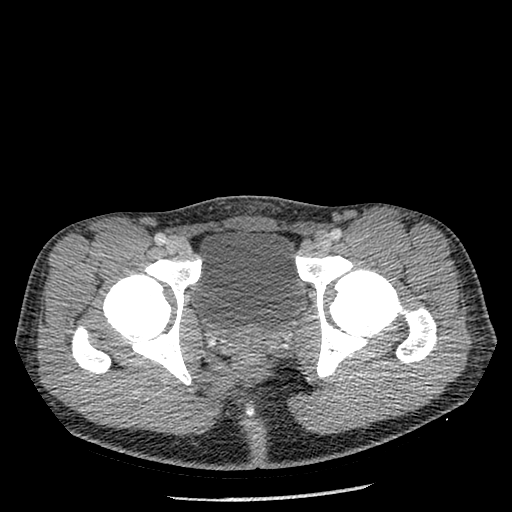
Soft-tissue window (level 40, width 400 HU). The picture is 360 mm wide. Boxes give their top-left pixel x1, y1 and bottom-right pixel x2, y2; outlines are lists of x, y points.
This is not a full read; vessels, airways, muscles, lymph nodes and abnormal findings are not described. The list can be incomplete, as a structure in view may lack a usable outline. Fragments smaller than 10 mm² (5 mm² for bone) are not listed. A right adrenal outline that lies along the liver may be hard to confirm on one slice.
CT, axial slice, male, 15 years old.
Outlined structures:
[{"structure": "urinary bladder", "location": ["outline [221, 233, 274, 234, 290, 242, 297, 274, 305, 291, 305, 304, 289, 325, 274, 331, 228, 332, 213, 328, 199, 318, 192, 294, 201, 276, 202, 243, 208, 236]"], "area": "about 47.3 cm² on this slice"},
{"structure": "rectum", "location": ["x1=229 y1=348 x2=266 y2=374"], "area": "about 3.8 cm² on this slice"},
{"structure": "right femoral head", "location": ["outline [79, 328, 84, 328, 86, 330, 86, 339, 90, 346, 106, 354, 109, 357, 110, 363, 105, 371, 96, 372, 86, 369, 76, 360, 72, 352, 72, 340, 76, 331]", "outline [134, 275, 146, 276, 158, 283, 161, 286, 161, 294, 170, 308, 169, 317, 161, 331, 142, 341, 132, 341, 127, 338, 109, 322, 103, 312, 105, 298, 113, 286, 124, 278]"], "area": "about 21.3 cm² on this slice"},
{"structure": "left femoral head", "location": ["outline [357, 270, 374, 272, 387, 280, 401, 307, 398, 314, 382, 330, 365, 337, 352, 335, 342, 329, 329, 308, 338, 294, 334, 287, 335, 284, 345, 275]", "x1=397 y1=309 x2=436 y2=362"], "area": "about 24.6 cm² on this slice"},
{"structure": "other bones", "location": ["outline [158, 260, 199, 260, 200, 262, 199, 277, 184, 288, 183, 308, 179, 321, 178, 333, 181, 356, 191, 379, 187, 384, 160, 363, 144, 357, 132, 348, 134, 342, 149, 340, 160, 333, 166, 334, 172, 328, 177, 315, 177, 301, 170, 285, 155, 279, 146, 271, 149, 265]", "outline [298, 256, 308, 258, 340, 256, 351, 263, 351, 269, 348, 273, 340, 278, 333, 279, 326, 285, 323, 293, 323, 312, 326, 321, 333, 328, 341, 329, 352, 336, 362, 337, 366, 343, 351, 355, 346, 356, 331, 374, 324, 377, 321, 377, 317, 371, 322, 334, 320, 320, 317, 316, 316, 289, 311, 282, 300, 277, 296, 264]"]},
{"structure": "outer skin contour", "location": ["outline [224, 196, 273, 196, 321, 206, 377, 202, 414, 210, 444, 224, 458, 238, 471, 260, 495, 335, 489, 359, 465, 401, 434, 421, 361, 453, 314, 465, 271, 471, 202, 471, 163, 465, 109, 451, 72, 433, 39, 391, 16, 342, 22, 301, 38, 254, 56, 233, 88, 218, 114, 212, 165, 212]"]}]